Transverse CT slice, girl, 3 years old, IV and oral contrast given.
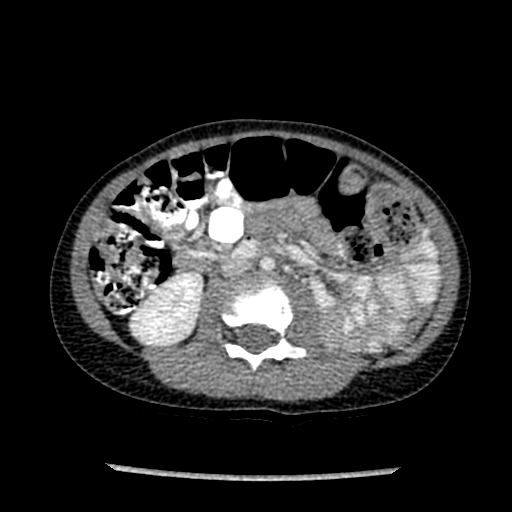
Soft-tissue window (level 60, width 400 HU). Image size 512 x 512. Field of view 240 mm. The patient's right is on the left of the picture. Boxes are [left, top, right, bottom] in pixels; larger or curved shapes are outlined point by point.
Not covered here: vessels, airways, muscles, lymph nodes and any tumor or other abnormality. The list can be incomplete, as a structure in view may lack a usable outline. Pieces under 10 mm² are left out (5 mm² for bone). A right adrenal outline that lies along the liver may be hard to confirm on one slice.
Outlined structures:
Large bowel: outline 163,156 171,160 173,193 187,210 177,225 162,228 161,237 173,256 174,269 156,282 134,306 121,315 113,315 98,299 88,274 86,251 115,196 140,171; outline 260,133 311,140 384,174 417,209 420,232 416,241 405,251 374,263 357,265 350,260 344,239 333,231 313,198 292,195 252,201 243,197 228,178 230,146 239,136; [417, 304, 435, 331]. Right kidney: outline 186,271 196,272 202,278 195,323 190,334 184,340 171,345 147,345 138,341 130,333 128,325 133,311 159,285. The small bowel is at outline 223,140 228,140 223,173 242,201 259,205 294,198 311,200 324,223 340,241 345,259 354,269 370,268 410,253 427,225 429,237 439,251 436,262 441,270 440,291 436,298 423,301 414,308 413,334 402,348 375,356 328,356 320,345 310,285 289,258 275,251 263,250 252,260 227,260 209,269 178,267 166,232 180,227 191,212 176,191 178,172 173,157 197,146. Bone: outline 274,286 278,287 287,298 287,304 292,314 290,322 282,332 261,323 250,322 231,326 223,319 222,316 224,314 237,314 234,305 236,302 254,296 259,291; outline 281,340 284,340 294,348 303,348 305,350 305,354 301,357 296,358 290,356 285,356 281,359 276,359 273,357 264,358 254,368 243,357 231,357 226,349 226,346 228,344 237,345 247,352 257,355 269,347 277,345. Body surface (skin): outline 221,120 310,123 352,134 406,165 445,203 467,249 470,294 457,345 443,369 427,386 400,401 352,411 305,415 202,411 156,405 118,393 88,375 69,356 56,333 51,315 50,274 58,241 76,204 102,175 123,160 173,133.